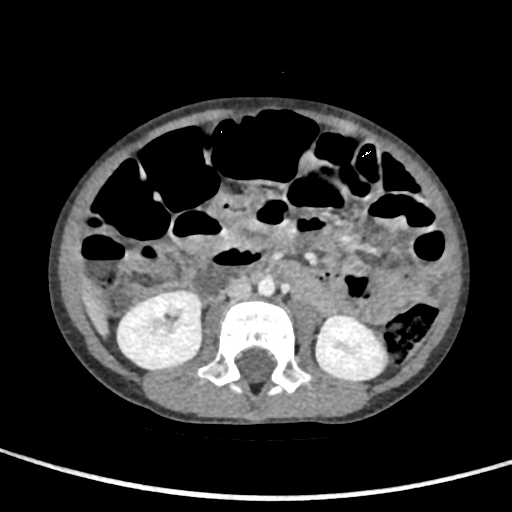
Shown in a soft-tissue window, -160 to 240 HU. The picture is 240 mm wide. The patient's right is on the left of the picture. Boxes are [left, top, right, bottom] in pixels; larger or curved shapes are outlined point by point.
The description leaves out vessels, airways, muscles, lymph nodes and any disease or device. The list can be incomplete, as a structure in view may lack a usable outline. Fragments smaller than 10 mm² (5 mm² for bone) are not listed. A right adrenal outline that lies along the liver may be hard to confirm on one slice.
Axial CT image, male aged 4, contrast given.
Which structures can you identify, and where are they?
| Organ or tissue | Where |
|---|---|
| Large intestine | outline 266,106 295,110 320,124 321,132 304,154 297,176 285,185 269,185 230,180 220,174 219,195 240,194 252,186 264,194 258,207 232,221 223,221 210,212 212,199 176,213 162,239 174,244 193,262 187,284 146,297 119,317 109,316 84,279 77,262 84,217 90,213 90,203 106,178 121,160 163,132 196,124 211,134 219,119; [346, 136, 359, 149]; outline 415,300 423,300 438,306 439,314 431,331 415,353 401,366 393,367 389,363 388,355 380,339 380,332 385,322 394,312; 60.4 cm² |
| Liver | outline 81,279 83,279 85,282 105,316 107,324 107,334 104,336 98,331 86,309 81,294; 1.5 cm² |
| Right kidney | outline 173,291 190,292 199,301 199,347 194,355 177,365 159,369 142,367 120,349 117,341 118,325 122,317 138,303; 11.6 cm² |
| Small intestine | outline 326,130 343,134 356,151 364,142 375,142 397,156 421,184 426,200 437,213 437,222 447,244 448,265 439,302 412,299 394,309 378,325 342,313 324,315 308,301 292,296 289,284 289,260 322,269 322,250 288,253 274,248 232,244 195,257 170,236 174,218 182,212 202,209 221,222 232,223 255,212 267,198 279,196 298,177 302,161; 60.7 cm² |
| Duodenum | outline 229,246 253,248 274,260 285,261 289,267 287,279 277,283 268,275 257,280 237,281 217,300 204,303 189,287 190,275 205,257; 7.4 cm² |
| Left kidney | outline 335,315 346,316 358,321 379,341 386,362 373,377 363,380 347,379 329,373 319,365 315,351 316,340 325,320; 7.7 cm² |
| Bones | outline 252,301 277,306 289,318 294,338 293,359 297,367 310,377 292,392 284,388 277,393 269,392 278,385 271,377 277,360 267,348 260,345 248,346 235,355 233,362 239,373 236,380 217,385 198,374 200,368 211,364 218,355 222,322 227,312 236,304; [232, 385, 240, 392] |
| Skin surface | outline 226,97 318,102 367,118 418,153 438,176 455,204 465,231 470,266 469,293 460,327 434,371 408,395 371,417 337,425 236,426 200,425 168,419 124,399 97,380 73,353 58,327 50,302 48,259 57,218 76,183 99,156 139,126 182,106 |